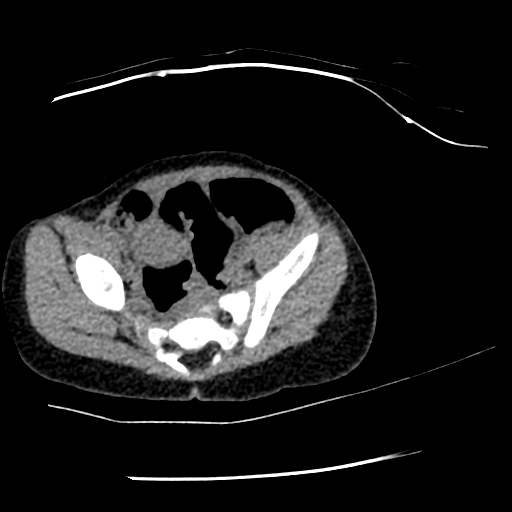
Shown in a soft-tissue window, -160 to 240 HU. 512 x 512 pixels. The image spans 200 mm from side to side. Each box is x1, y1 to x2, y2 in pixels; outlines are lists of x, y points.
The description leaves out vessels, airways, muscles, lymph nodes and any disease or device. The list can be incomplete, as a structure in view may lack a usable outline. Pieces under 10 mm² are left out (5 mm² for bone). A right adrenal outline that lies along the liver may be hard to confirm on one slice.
Axial CT image, male under 2 years old.
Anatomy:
| Organ or tissue | Where |
|---|---|
| Small intestine | outline [134, 189, 140, 189, 147, 192, 153, 198, 154, 206, 153, 210, 140, 227, 130, 233, 123, 233, 114, 226, 112, 222, 112, 212, 116, 202, 123, 195] |
| Large intestine | outline [219, 175, 256, 176, 275, 182, 293, 199, 295, 220, 289, 227, 264, 235, 248, 247, 233, 279, 220, 297, 183, 315, 157, 315, 139, 288, 141, 265, 144, 262, 171, 264, 186, 249, 184, 240, 173, 229, 156, 220, 158, 199, 166, 188, 175, 184, 208, 180] |
| Urinary bladder | outline [158, 228, 165, 228, 171, 230, 179, 237, 184, 245, 181, 254, 171, 262, 155, 263, 147, 261, 142, 255, 142, 241, 144, 236, 147, 232] |
| Bones | outline [87, 253, 104, 259, 121, 278, 124, 303, 120, 309, 114, 310, 96, 304, 82, 289, 75, 268, 75, 262, 79, 256]; outline [189, 317, 210, 318, 225, 330, 233, 329, 237, 340, 234, 345, 228, 349, 223, 348, 221, 344, 214, 339, 208, 340, 198, 347, 185, 348, 168, 335, 161, 336, 159, 338, 159, 345, 166, 353, 177, 355, 176, 360, 186, 369, 187, 372, 184, 373, 174, 369, 165, 361, 154, 356, 155, 344, 149, 339, 148, 334, 151, 328, 158, 328, 167, 332]; x1=212 y1=354 x2=221 y2=365; outline [241, 291, 247, 292, 250, 304, 246, 318, 239, 325, 234, 321, 234, 318, 231, 313, 220, 306, 219, 300, 223, 296]; outline [314, 233, 317, 235, 317, 243, 311, 260, 300, 276, 281, 296, 263, 336, 252, 347, 247, 346, 245, 338, 250, 326, 255, 302, 256, 282, 275, 268, 306, 236] |
| Skin surface | outline [196, 152, 233, 152, 256, 159, 312, 188, 343, 219, 365, 257, 375, 290, 375, 327, 362, 359, 349, 372, 331, 381, 249, 401, 126, 399, 77, 389, 35, 371, 20, 352, 8, 317, 1, 307, 5, 303, 0, 260, 12, 239, 33, 220, 86, 198, 141, 166] |